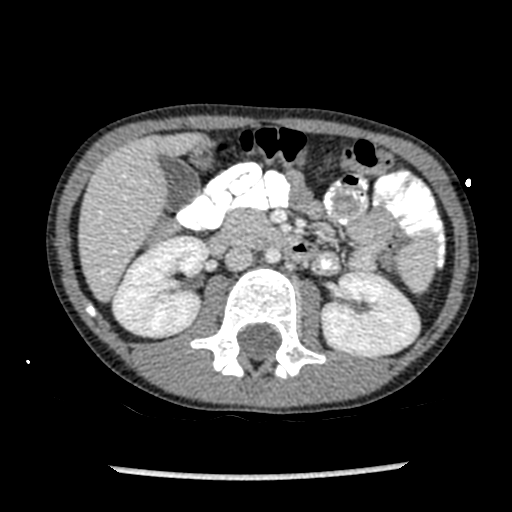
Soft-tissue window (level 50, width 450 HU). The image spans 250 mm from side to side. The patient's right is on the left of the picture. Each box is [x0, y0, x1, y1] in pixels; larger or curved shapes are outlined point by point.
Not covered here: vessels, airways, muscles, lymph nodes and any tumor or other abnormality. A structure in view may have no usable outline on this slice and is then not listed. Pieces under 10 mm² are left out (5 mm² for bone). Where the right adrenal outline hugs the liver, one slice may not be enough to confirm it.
Axial CT image, boy, 6 years old, IV and oral contrast given.
Anatomy:
The liver is at outline 179,134 190,135 192,139 174,153 162,152 157,156 166,183 165,203 125,266 114,294 103,301 88,283 79,249 80,215 92,176 110,154 126,144 147,136; about 23.3 cm² on this slice. The right kidney is at outline 184,236 198,239 205,250 203,261 178,279 180,283 190,284 202,296 197,317 187,327 168,337 131,333 114,314 114,300 120,284 145,252; about 16.0 cm² on this slice. The gallbladder is at outline 161,157 167,157 183,162 188,165 196,174 199,182 199,190 195,197 188,203 172,209 168,209 166,207 169,198 169,183 160,163; about 3.3 cm² on this slice. Small intestine: outline 245,161 271,168 287,178 289,192 286,204 275,210 235,207 227,213 219,228 213,232 197,233 187,229 179,221 176,213 194,201 212,177; outline 396,170 406,170 420,176 433,196 443,223 446,242 445,258 440,269 437,233 433,229 408,232 393,212 382,204 369,205 354,218 339,224 334,223 323,209 322,198 341,173 351,171 367,176 380,176; about 23.6 cm² on this slice. Pancreas at outline 236,209 255,209 261,211 280,234 281,243 269,247 256,247 236,242 231,244 221,255 217,255 211,248 212,242 228,215; about 4.9 cm² on this slice. Large intestine at outline 260,124 283,126 306,132 309,148 303,161 290,167 279,168 243,156 237,146 238,132 243,128; outline 354,138 364,139 389,149 394,156 393,165 388,170 380,173 369,173 358,169 344,167 340,163 341,150 350,140; outline 377,207 386,209 405,233 405,240 394,256 395,271 388,270 382,265 382,247 378,242 354,239 347,230 350,222; about 14.3 cm² on this slice. Spinal canal: outline 250,325 270,326 275,328 278,331 280,337 280,344 278,347 268,353 259,356 250,355 244,351 239,342 239,335 245,327. Left kidney: outline 345,273 378,277 405,297 418,320 416,333 406,345 388,354 360,356 335,349 327,343 321,328 322,310 329,304 341,301 335,280; about 14.7 cm² on this slice. The spleen is at outline 423,231 429,232 435,240 436,261 427,288 422,293 416,293 401,277 394,256 411,238; about 4.5 cm² on this slice. Skeleton at outline 257,269 278,272 294,286 299,295 295,295 299,307 296,309 298,340 306,349 323,355 323,363 306,363 292,376 279,376 276,373 279,362 275,356 282,338 278,329 267,321 248,323 236,334 239,347 236,359 243,372 240,376 217,371 212,363 214,353 210,349 190,345 195,339 208,338 218,332 233,287 243,275. The outer skin contour is at outline 192,103 343,112 402,130 429,145 448,163 464,189 475,223 477,281 469,307 455,333 418,376 386,397 351,409 297,415 206,411 171,403 136,387 111,370 92,351 62,306 48,267 46,227 58,180 74,153 101,128 139,112.